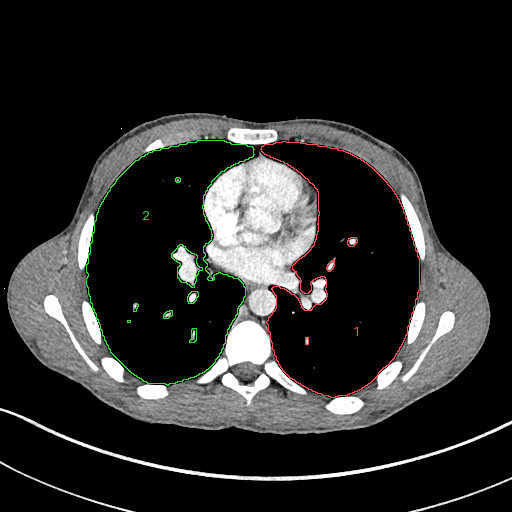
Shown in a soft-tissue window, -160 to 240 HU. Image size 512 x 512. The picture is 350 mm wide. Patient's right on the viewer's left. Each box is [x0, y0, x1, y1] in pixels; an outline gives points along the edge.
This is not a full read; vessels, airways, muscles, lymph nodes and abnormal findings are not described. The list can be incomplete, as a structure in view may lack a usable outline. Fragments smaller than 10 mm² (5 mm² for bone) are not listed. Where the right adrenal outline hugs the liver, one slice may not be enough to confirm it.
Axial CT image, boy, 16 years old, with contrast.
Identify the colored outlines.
1: left lung
2: right lung
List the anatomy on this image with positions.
| Organ or tissue | Where |
|---|---|
| Vertebral canal | [234, 361, 257, 380] |
| Right lung | outline 197,140 224,140 254,149 252,157 228,167 211,182 203,196 202,206 212,234 211,240 203,247 203,259 207,263 205,269 209,273 207,278 212,280 218,272 238,278 245,287 245,296 227,330 219,356 208,369 168,385 147,383 131,373 110,352 90,302 86,264 94,221 110,187 135,160 153,150 with a hole 180,244 197,256 196,263 202,268 193,287 177,276 180,263 171,254 with a hole 192,291 198,295 189,303 187,297 with a hole 193,328 196,329 196,339 190,342 |
| Left lung | outline 282,141 337,148 371,166 399,199 419,258 419,290 407,334 399,350 370,383 347,395 322,395 296,382 282,370 272,349 266,321 276,307 273,286 294,294 305,310 320,304 327,295 323,276 314,279 310,283 311,290 304,293 300,290 301,281 292,269 292,265 314,244 318,230 318,192 295,169 260,149 264,144 with a hole 351,237 357,240 352,246 347,243 |
| Heart | outline 257,157 289,167 309,184 316,195 314,240 291,264 293,283 288,286 243,278 221,269 210,260 206,251 214,237 204,208 208,190 222,173 |
| Esophagus | [246, 282, 266, 292] |
| Bone | outline 49,295 53,295 57,298 63,317 70,331 84,353 96,366 96,370 92,369 77,350 65,326 58,319 46,312 44,307 44,300; outline 91,216 93,218 93,223 91,236 89,239 87,257 84,265 81,268 78,263 78,244 84,225; outline 84,302 86,302 90,306 97,322 100,333 99,343 97,343 92,338 84,321 82,312 82,305; [102, 358, 123, 381]; [138, 385, 167, 399]; [147, 140, 163, 150]; outline 242,322 252,322 261,327 265,332 269,343 268,356 259,364 248,360 231,365 229,364 224,371 217,374 209,381 200,382 199,380 209,372 219,360 222,358 226,360 228,358 226,354 228,336 232,329; outline 227,373 231,374 237,380 237,383 241,386 253,386 255,384 255,381 262,374 264,374 269,379 269,382 263,389 257,391 248,403 248,401 240,393 224,385 222,382 222,378; [228, 128, 276, 143]; outline 271,362 274,362 292,382 299,386 305,392 298,393 296,391 293,391 272,377 265,369 265,365; [326, 397, 362, 414]; outline 394,362 399,362 401,364 401,367 397,375 389,384 379,389 379,374; outline 402,196 404,196 410,203 421,226 424,239 423,258 420,256 416,246 410,223 402,202; outline 428,347 429,348 417,369 409,378 404,381 402,378 414,366 419,357; outline 419,303 422,303 425,307 424,318 418,334 415,339 409,343 408,332 410,323 415,308; outline 446,311 449,311 454,315 453,326 449,331 442,334 432,342 432,339 438,327 440,317 |
| Body surface (skin) | outline 192,112 248,122 298,118 331,120 358,128 399,152 419,179 427,211 440,242 477,279 487,298 487,333 466,367 445,385 370,427 273,435 246,429 194,429 141,421 109,406 43,364 21,338 10,316 8,286 15,268 30,251 70,222 96,161 109,146 141,124 164,116 |